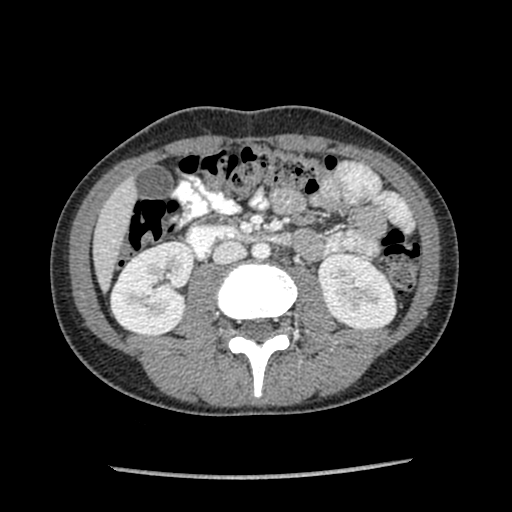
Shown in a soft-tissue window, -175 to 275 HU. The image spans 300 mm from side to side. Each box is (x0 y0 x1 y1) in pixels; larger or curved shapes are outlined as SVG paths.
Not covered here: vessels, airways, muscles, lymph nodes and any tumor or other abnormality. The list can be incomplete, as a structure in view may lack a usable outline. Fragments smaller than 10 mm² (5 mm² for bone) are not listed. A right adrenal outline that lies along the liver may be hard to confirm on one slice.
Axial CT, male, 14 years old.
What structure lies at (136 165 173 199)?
Gallbladder.
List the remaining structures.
Liver: outline M130 174L132 175L136 196L119 243L107 290L104 291L98 280L94 263L96 226L106 201Z; area 8.7 cm²
Right kidney: outline M172 241L186 244L193 252L189 277L177 288L185 303L183 316L175 327L161 334L131 331L117 321L112 311L110 297L114 284L122 269L135 256Z; area 19.9 cm²
Large bowel: outline M141 199L149 202L174 200L179 206L175 229L164 239L151 243L132 254L117 268L116 262L134 207L136 202Z; outline M249 141L310 158L333 153L338 158V164L335 169L318 174L320 187L316 193L305 194L287 185L261 184L242 198L210 187L202 176L181 172L175 166L177 159L183 155L213 154L222 149L235 152Z; (378 225 421 293); area 33.9 cm²
Small bowel: outline M178 174L198 178L206 189L218 191L227 198L233 199L239 204L243 211L237 215H227L215 212L207 213L178 228L181 205L174 197L178 184Z; outline M343 160L367 165L387 190L399 194L413 214L415 228L409 233L389 221L373 258L351 251H336L318 261H309L294 251L295 232L301 228H310L323 235L341 232L353 225L351 213L346 208L331 210L308 205L296 213L275 214L271 208L261 211L251 207L248 200L259 188L267 192L271 188L283 187L303 196H316L322 190L323 177L336 172Z; area 33.2 cm²
Duodenum: outline M202 224L228 225L249 236L289 233L292 234L295 239L293 244L289 247L261 240L248 242L236 239H223L213 247L206 260L200 261L196 258L193 248L186 239V233L192 226Z; area 5.9 cm²
Left kidney: outline M338 254L355 256L374 266L385 277L395 301V313L386 324L372 329L359 328L339 320L330 312L318 271L328 257Z; area 15.0 cm²
Bone: outline M243 265L265 266L268 269L275 267L284 271L296 287L295 300L275 318L256 317L238 320L226 315L219 307L217 294L226 285L231 274Z; outline M280 334H283L287 337L289 344L285 349H277L270 354L263 373L261 395L257 397L254 395V378L249 358L243 352L234 353L229 347V341L234 337L240 336L251 340L260 349L266 340Z
Body surface (skin): outline M286 105L320 108L368 128L407 155L442 196L455 228L459 266L453 308L440 338L415 368L394 383L351 403L320 411L286 415H196L157 407L114 389L76 356L60 329L54 310L50 254L56 224L68 198L84 176L110 151L172 112L196 106L253 110Z